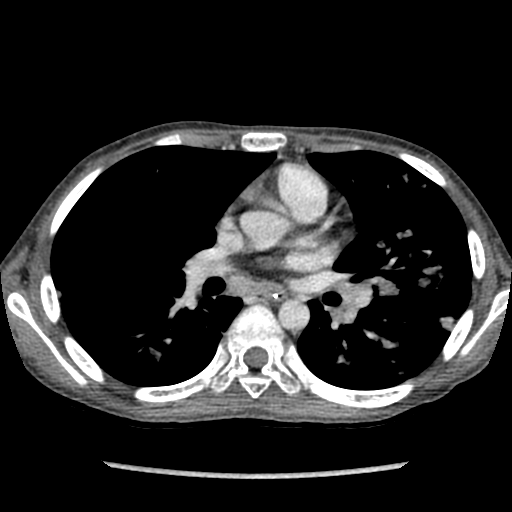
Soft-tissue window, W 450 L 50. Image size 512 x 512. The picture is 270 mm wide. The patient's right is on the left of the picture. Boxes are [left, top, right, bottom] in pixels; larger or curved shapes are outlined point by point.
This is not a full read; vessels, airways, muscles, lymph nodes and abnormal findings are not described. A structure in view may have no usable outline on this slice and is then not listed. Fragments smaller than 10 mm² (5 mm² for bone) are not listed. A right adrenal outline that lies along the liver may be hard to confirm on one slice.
Axial CT image, 12-year-old boy, IV contrast given.
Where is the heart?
Outline 290,163 313,168 337,189 348,207 352,227 346,243 328,266 304,275 278,276 255,269 237,255 225,237 223,219 232,202 254,180 273,168.
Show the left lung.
Outline 359,150 379,152 404,162 447,195 465,226 471,264 467,306 458,317 440,315 437,318 437,323 448,333 439,352 417,374 378,389 351,389 329,383 313,373 298,352 298,339 310,321 308,303 311,300 322,306 329,315 330,328 336,332 340,327 353,324 376,292 382,297 400,293 400,288 386,273 406,268 404,265 395,267 397,255 392,255 379,267 379,273 361,280 355,279 357,271 335,269 335,262 360,232 346,196 311,165 308,157 316,152 339,154 with a hole 408,227 414,234 398,240 395,233 with a hole 382,238 393,243 387,256 375,246 375,242 with a hole 438,262 444,273 439,288 434,288 435,277 427,287 420,288 417,278 421,269 with a hole 362,327 373,328 393,341 398,340 400,347 394,350 381,348 365,337 with a hole 339,353 353,361 348,366 336,365 334,362; [322, 292, 340, 305].
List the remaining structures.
- Spinal canal: [245, 348, 266, 367]
- Right lung: outline 157,146 270,154 273,158 219,216 213,226 213,244 192,253 179,268 185,285 178,297 172,296 173,303 167,309 166,317 169,322 185,308 193,312 202,298 214,300 219,296 230,296 241,300 239,310 225,330 219,331 221,336 213,356 200,371 182,381 168,385 134,385 101,367 70,330 62,312 62,291 54,284 52,276 52,246 70,211 101,174 121,160 with a hole 168,335 174,339 166,346 161,339 with a hole 143,345 151,345 164,354 158,362 150,358 146,348 137,354; [203, 278, 224, 295]
- Esophagus: outline 269,283 275,283 283,287 286,292 286,296 283,300 273,301 262,294 262,287
- Bones: outline 14,292 18,293 25,300 36,325 53,344 58,353 65,361 83,377 85,383 81,384 76,381 60,363 39,334 24,319 16,315 8,307 7,299 9,295; outline 45,276 50,277 57,296 59,315 55,321 52,321 47,316 41,300 40,286; outline 98,169 99,172 70,208 56,230 52,233 51,224 55,213 61,203 67,195 86,176; outline 66,338 71,338 93,360 101,372 101,381 95,380 86,374 72,359 66,348; outline 254,306 270,312 279,327 280,331 273,334 280,339 283,347 280,361 289,371 292,369 286,354 293,346 305,367 332,386 375,391 409,384 410,390 387,405 357,407 327,400 303,384 300,389 289,393 272,379 257,397 253,397 239,379 270,377 262,373 268,362 267,351 259,345 252,345 242,358 247,372 236,375 220,391 213,391 209,384 205,384 177,400 151,402 136,396 142,388 171,386 196,376 212,361 220,345 225,354 222,364 226,366 232,357 228,342 234,335 234,324; [157, 135, 180, 144]; outline 250,132 280,133 285,138 285,144 274,149 247,149 242,145 242,137; outline 402,154 413,156 429,164 442,176 445,183 441,185 426,176 405,161 401,157; outline 469,310 472,312 472,321 470,328 461,345 455,353 451,357 446,359 444,355 444,346 456,324 462,316; outline 505,290 508,291 506,294 506,303 504,305 504,309 486,327 471,348 465,354 462,354 462,349 478,332 487,319 494,298 500,292; outline 471,231 473,231 479,238 484,252 485,266 483,273 480,277 477,277 475,275 472,266 472,259 468,242 468,235
- Skin surface: outline 184,121 351,128 411,142 440,158 473,193 510,248 510,303 485,365 439,399 387,419 365,423 283,423 256,419 148,423 88,407 42,384 28,370 20,355 1,301 1,257 53,189 85,157 136,132